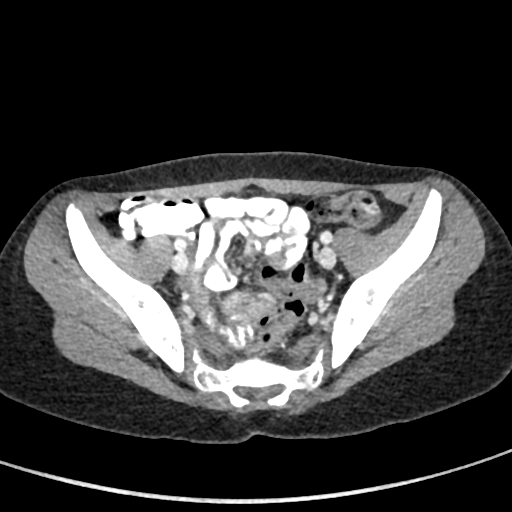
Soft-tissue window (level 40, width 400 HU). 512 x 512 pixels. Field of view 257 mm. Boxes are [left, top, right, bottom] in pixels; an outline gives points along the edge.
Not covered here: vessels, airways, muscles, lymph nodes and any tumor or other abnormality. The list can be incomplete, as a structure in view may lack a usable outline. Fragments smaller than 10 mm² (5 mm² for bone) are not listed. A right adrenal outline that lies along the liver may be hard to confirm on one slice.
Axial CT image, 9-year-old girl, contrast given.
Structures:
[{"structure": "small intestine", "location": ["outline 234,196 280,198 301,207 310,220 305,251 292,266 284,269 268,260 246,258 243,254 244,236 236,233 232,237 224,257 236,277 243,284 277,299 257,311 253,319 256,335 242,351 237,352 198,319 189,302 189,292 178,285 190,267 186,239 170,233 140,235 132,211 133,207 151,202 155,197 205,199"]},
{"structure": "large intestine", "location": ["outline 137,193 146,194 151,198 151,200 145,203 134,205 130,209 133,215 133,226 136,235 133,239 129,240 123,237 122,230 118,223 120,206 126,197", "outline 301,259 308,263 315,277 325,279 325,290 279,343 269,349 262,349 257,343 256,316 261,309 274,305 279,300 260,287 256,280 256,271 265,262 278,270 288,270", "[302, 189, 383, 230]"]},
{"structure": "bones", "location": ["outline 71,204 81,212 101,250 128,275 151,287 168,306 180,331 183,346 181,371 173,369 141,339 123,308 81,266 66,223 66,211", "outline 194,350 197,351 204,364 222,371 251,359 258,359 289,370 303,370 315,361 321,350 320,363 323,373 316,386 308,385 293,389 282,405 268,403 268,400 279,395 286,388 282,383 267,386 235,385 232,391 248,401 238,407 231,403 228,395 223,391 203,390 196,385 194,371 197,364 193,359", "outline 433,189 441,197 441,209 431,251 394,291 383,308 385,311 379,314 362,340 338,366 333,367 332,333 343,297 360,276 381,265 403,243"]},
{"structure": "skin surface", "location": ["outline 259,151 311,152 381,164 431,168 451,175 472,190 510,234 510,377 481,398 440,415 414,423 392,425 358,437 339,440 257,438 220,447 101,433 46,417 1,398 1,243 41,196 74,178 194,155"]}]